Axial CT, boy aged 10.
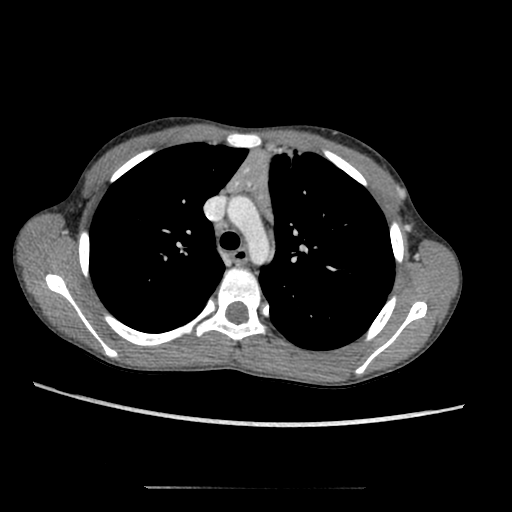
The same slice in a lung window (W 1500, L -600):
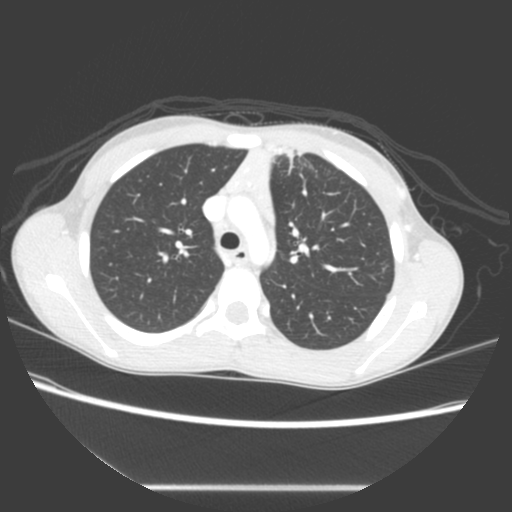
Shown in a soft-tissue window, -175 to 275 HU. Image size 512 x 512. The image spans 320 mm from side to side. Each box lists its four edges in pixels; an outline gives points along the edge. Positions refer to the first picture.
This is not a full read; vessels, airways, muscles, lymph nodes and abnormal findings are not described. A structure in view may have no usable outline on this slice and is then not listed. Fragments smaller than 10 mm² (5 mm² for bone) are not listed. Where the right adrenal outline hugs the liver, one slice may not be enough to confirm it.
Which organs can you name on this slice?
Right lung, thymus, spinal canal, esophagus and left lung.
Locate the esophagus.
At left=228, top=247, right=247, bottom=264.
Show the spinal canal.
Outline (235, 301) (239, 301) (246, 306) (247, 317) (241, 323) (236, 323) (232, 321) (227, 315) (228, 306).
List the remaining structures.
Right lung: outline (183, 144) (246, 150) (243, 160) (227, 182) (201, 206) (203, 215) (211, 223) (214, 248) (223, 263) (223, 272) (194, 317) (166, 331) (141, 331) (112, 313) (94, 286) (90, 274) (90, 227) (104, 195) (119, 178) (153, 154) with a hole (177, 241) (188, 246) (186, 256) (179, 253) (175, 246)
Thymus: outline (258, 147) (272, 153) (267, 171) (267, 190) (273, 224) (271, 224) (262, 214) (247, 191) (237, 191) (233, 193) (223, 193) (221, 191) (236, 174) (246, 159) (249, 150)
Left lung: outline (306, 152) (330, 162) (369, 193) (385, 219) (393, 255) (393, 283) (381, 308) (358, 337) (332, 349) (301, 347) (281, 333) (272, 322) (270, 303) (260, 284) (262, 269) (272, 262) (276, 253) (270, 168) (275, 158) (283, 155) (289, 159) (291, 168) (294, 157) with a hole (300, 243) (308, 247) (307, 255) (296, 251) with a hole (291, 251) (298, 256) (294, 264) (289, 260) with a hole (326, 265) (340, 269) (331, 272) (325, 267)
Skeleton: outline (48, 274) (58, 275) (63, 280) (69, 294) (83, 316) (97, 336) (110, 349) (115, 351) (115, 356) (108, 355) (105, 352) (99, 340) (88, 329) (74, 306) (64, 296) (51, 290) (48, 287) (45, 280); outline (83, 233) (85, 233) (88, 238) (88, 264) (87, 273) (85, 275) (82, 271) (79, 261) (79, 241); outline (210, 300) (213, 302) (214, 309) (199, 319) (192, 326) (190, 331) (183, 332) (180, 335) (168, 341) (155, 345) (139, 345) (127, 340) (116, 332) (106, 320) (106, 317) (109, 316) (123, 325) (138, 332) (145, 334) (162, 334) (181, 328) (193, 321) (203, 311); outline (148, 150) (151, 150) (151, 153) (117, 178) (112, 181) (111, 180) (113, 174) (126, 162) (134, 156); outline (233, 269) (244, 270) (255, 280) (259, 292) (259, 303) (255, 312) (258, 321) (263, 326) (263, 332) (247, 335) (240, 339) (233, 339) (215, 329) (204, 331) (198, 335) (196, 333) (198, 326) (210, 319) (218, 310) (220, 288) (226, 274) with a hole (238, 300) (243, 302) (248, 308) (249, 319) (245, 323) (236, 325) (227, 320) (225, 309) (230, 303); outline (234, 134) (253, 135) (256, 136) (260, 142) (257, 145) (250, 147) (234, 145) (228, 140) (229, 136); left=264, top=307, right=267, bottom=313; outline (326, 151) (338, 156) (356, 169) (364, 178) (366, 182) (365, 184) (361, 183) (352, 177) (333, 162) (325, 154); outline (417, 301) (422, 301) (425, 303) (425, 315) (421, 318) (412, 320) (407, 324) (396, 338) (369, 362) (361, 373) (357, 373) (356, 370) (398, 330) (407, 317) (411, 307); outline (394, 297) (395, 304) (388, 320) (377, 334) (368, 339) (368, 332) (374, 320) (384, 306); outline (395, 223) (401, 233) (404, 248) (403, 256) (400, 261) (394, 255) (390, 237) (391, 227)
Outer skin contour: outline (177, 116) (251, 128) (295, 124) (319, 126) (347, 134) (378, 153) (400, 177) (423, 220) (450, 246) (461, 270) (459, 298) (447, 323) (432, 343) (413, 360) (383, 377) (352, 387) (326, 389) (224, 369) (166, 374) (125, 371) (90, 357) (56, 334) (35, 313) (18, 281) (13, 262) (18, 233) (37, 213) (65, 198) (93, 157) (113, 138) (140, 124)